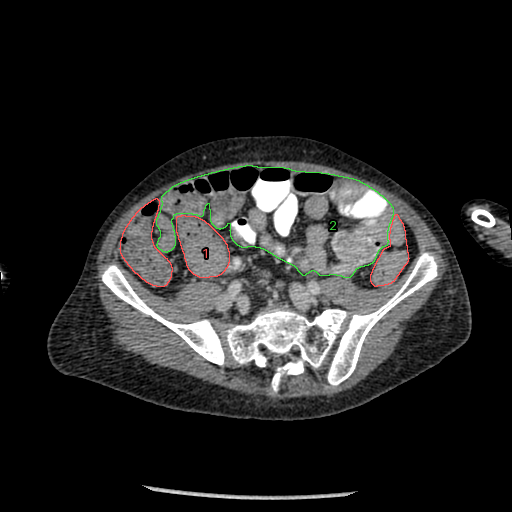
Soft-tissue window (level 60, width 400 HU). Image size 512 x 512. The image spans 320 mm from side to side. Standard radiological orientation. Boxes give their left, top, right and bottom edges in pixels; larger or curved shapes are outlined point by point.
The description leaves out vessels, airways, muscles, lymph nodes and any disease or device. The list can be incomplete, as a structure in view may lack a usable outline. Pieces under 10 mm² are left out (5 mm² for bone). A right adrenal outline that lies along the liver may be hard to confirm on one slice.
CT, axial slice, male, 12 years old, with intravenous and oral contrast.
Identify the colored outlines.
1: large intestine
2: small intestine
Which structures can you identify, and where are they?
- Small intestine: outline (245, 165) (328, 173) (368, 185) (393, 207) (387, 245) (378, 251) (372, 263) (357, 268) (350, 277) (319, 275) (313, 270) (302, 275) (293, 265) (262, 248) (237, 245) (230, 236) (229, 223) (220, 229) (211, 223) (208, 203) (202, 216) (175, 214) (171, 220) (174, 247) (167, 252) (157, 247) (160, 231) (156, 219) (162, 204) (161, 196) (166, 191) (197, 176)
- Large intestine: outline (155, 198) (159, 200) (159, 205) (152, 227) (151, 238) (154, 246) (167, 258) (172, 267) (171, 277) (164, 286) (152, 285) (142, 279) (124, 260) (119, 248) (122, 233) (131, 218) (141, 207); left=176, top=215, right=229, bottom=277; outline (395, 214) (398, 215) (404, 226) (409, 258) (394, 281) (388, 284) (374, 286) (370, 281) (370, 274) (382, 250) (390, 245) (389, 233)
- Bones: outline (110, 266) (115, 266) (136, 295) (150, 309) (165, 320) (176, 324) (189, 324) (203, 320) (208, 321) (220, 342) (224, 355) (223, 363) (220, 365) (206, 359) (173, 330) (115, 294) (102, 280) (103, 274); outline (327, 309) (341, 310) (345, 312) (345, 317) (317, 366) (302, 358) (302, 351) (297, 344) (292, 344) (287, 351) (277, 352) (264, 343) (258, 343) (257, 351) (265, 358) (263, 366) (257, 365) (254, 359) (241, 363) (234, 357) (228, 341) (228, 330) (236, 326) (249, 325) (258, 316) (275, 311) (290, 312) (311, 323); outline (299, 361) (301, 361) (303, 365) (303, 371) (298, 374) (289, 374) (286, 369) (281, 369) (279, 371) (280, 376) (275, 390) (273, 388) (272, 381) (274, 376) (278, 372) (278, 368) (282, 368) (290, 362) (297, 363); outline (425, 253) (433, 257) (437, 274) (400, 300) (371, 327) (362, 342) (353, 371) (339, 383) (335, 385) (330, 383) (328, 374) (342, 336) (349, 328) (352, 317) (355, 314) (367, 315) (373, 313) (385, 305) (401, 289) (419, 258); left=471, top=209, right=495, bottom=227
- Skin surface: outline (241, 136) (295, 136) (323, 142) (369, 164) (416, 198) (445, 233) (461, 270) (471, 310) (471, 326) (465, 341) (432, 367) (362, 405) (324, 417) (286, 421) (171, 409) (60, 371) (48, 355) (48, 334) (80, 276) (98, 230) (110, 213) (145, 177) (176, 155) (200, 144); left=462, top=199, right=511, bottom=266